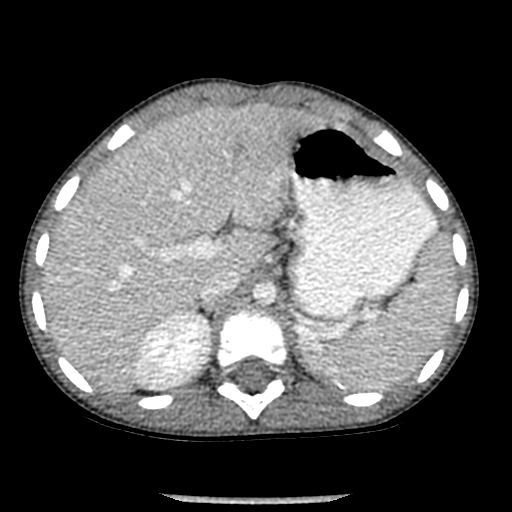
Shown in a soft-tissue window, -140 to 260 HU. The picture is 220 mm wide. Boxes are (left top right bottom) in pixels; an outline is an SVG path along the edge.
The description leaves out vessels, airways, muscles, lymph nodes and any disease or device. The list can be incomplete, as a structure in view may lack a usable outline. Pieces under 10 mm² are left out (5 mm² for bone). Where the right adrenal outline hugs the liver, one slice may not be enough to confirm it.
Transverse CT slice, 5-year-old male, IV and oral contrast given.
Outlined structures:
| Structure | Location |
|---|---|
| Liver | outline M254 101L314 114L291 132L287 142L288 200L284 212L269 229L275 236L274 246L244 280L216 304L171 312L143 333L133 355L131 382L134 387L131 391L97 392L61 350L46 318L44 267L59 220L89 175L150 126L205 105L234 107Z |
| Right kidney | outline M189 309L200 312L209 325L210 351L201 369L186 382L171 389L154 390L138 385L133 378L132 362L141 340L164 318Z |
| Vertebral canal | (233 357 270 391) |
| Stomach | outline M321 119L341 122L370 142L419 188L438 221L436 232L421 246L414 268L403 283L377 301L337 319L315 317L300 311L292 300L289 285V258L295 247L296 222L289 165L290 143L297 129Z |
| Large bowel | (295 318 336 347) |
| Spleen | outline M444 230L449 235L456 263L457 297L449 328L428 358L400 381L376 391L339 389L307 373L301 358L382 314L398 290L415 279L424 247Z |
| Bone | (32 292 46 329); (35 233 49 265); (55 176 79 210); (59 358 91 392); (107 124 134 149); (140 395 171 409); outline M241 313H245L249 317L257 314H259V318L264 317L267 319L270 317L280 329L282 345L272 348L273 352L278 348H282L285 351V358L280 363H273L253 354L227 365L220 363L218 358L219 351L224 350L228 353L231 351L221 345L220 333L224 328V322L228 321L230 317Z; outline M275 380H280L284 389L278 396L266 404L255 418L250 417L235 401L221 394L218 390L220 386L227 382L235 385L237 389L243 394L254 396L257 394H262L268 385Z; (345 392 381 406); (374 130 401 155); (418 350 443 382); (426 179 448 209); (453 234 466 265); (455 288 468 321) |
| Body surface (skin) | outline M197 78H226L254 83L300 81L338 92L369 108L395 127L429 161L449 187L466 220L475 249L477 307L467 340L452 367L422 400L404 413L377 425L341 431L241 437L163 435L119 425L90 413L69 398L40 364L26 333L19 304L22 255L40 205L70 163L115 119L152 94Z |